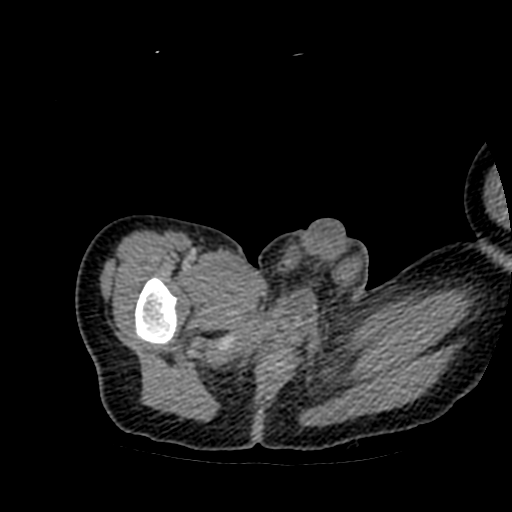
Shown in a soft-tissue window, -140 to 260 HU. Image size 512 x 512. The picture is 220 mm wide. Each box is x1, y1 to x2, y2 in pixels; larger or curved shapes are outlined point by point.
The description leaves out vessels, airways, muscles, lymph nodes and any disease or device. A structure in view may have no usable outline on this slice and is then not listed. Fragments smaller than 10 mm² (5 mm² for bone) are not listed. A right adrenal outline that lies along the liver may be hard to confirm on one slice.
Axial CT image, boy under 2 years old, IV and oral contrast given.
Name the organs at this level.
Right proximal femur and gonads (testes).
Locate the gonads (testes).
At x1=277 y1=244 x2=303 y2=272; x1=332 y1=253 x2=363 y2=288.
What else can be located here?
Right proximal femur: x1=135 y1=277 x2=177 y2=344
Skin surface: outline [482, 151, 493, 163, 510, 220, 510, 293, 499, 332, 483, 370, 443, 413, 400, 431, 360, 435, 343, 443, 315, 449, 272, 448, 259, 443, 243, 449, 191, 447, 131, 433, 112, 418, 102, 396, 100, 369, 82, 335, 76, 307, 78, 277, 86, 253, 109, 224, 128, 216, 151, 215, 205, 226, 237, 243, 245, 262, 254, 269, 263, 250, 275, 239, 329, 218, 338, 221, 349, 237, 364, 246, 368, 260, 366, 286, 372, 289, 413, 270, 421, 258, 438, 248, 455, 242, 471, 242, 475, 238, 466, 216, 464, 188, 472, 163]